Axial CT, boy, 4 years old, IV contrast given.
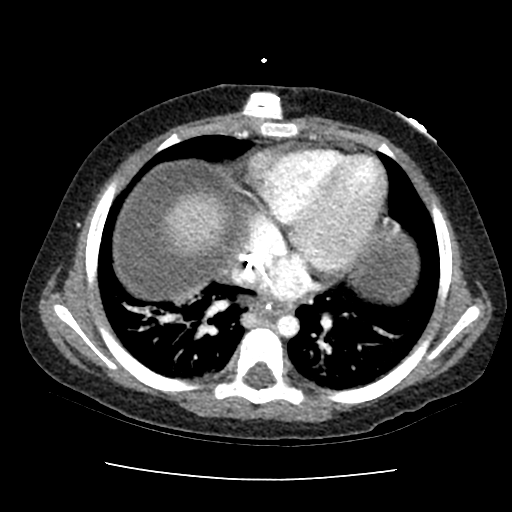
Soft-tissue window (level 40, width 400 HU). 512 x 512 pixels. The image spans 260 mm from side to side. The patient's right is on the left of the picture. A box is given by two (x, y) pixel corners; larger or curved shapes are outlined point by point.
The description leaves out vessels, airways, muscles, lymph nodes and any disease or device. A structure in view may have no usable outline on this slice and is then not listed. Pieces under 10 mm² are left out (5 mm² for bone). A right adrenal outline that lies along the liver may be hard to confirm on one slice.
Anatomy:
| Organ or tissue | Where |
|---|---|
| Right lung | outline (113, 216) (109, 238) (109, 262) (113, 275) (124, 294) (120, 300) (117, 295) (113, 297) (127, 311) (138, 314) (141, 322) (136, 327) (126, 327) (123, 331) (137, 334) (144, 332) (147, 336) (147, 343) (154, 346) (162, 341) (159, 335) (151, 337) (149, 330) (157, 326) (166, 328) (182, 325) (184, 327) (169, 345) (174, 346) (184, 334) (188, 331) (191, 333) (194, 349) (187, 359) (189, 366) (184, 371) (176, 366) (186, 349) (184, 345) (171, 358) (170, 368) (163, 369) (158, 367) (152, 359) (146, 356) (139, 357) (133, 353) (124, 344) (110, 322) (102, 299) (98, 273) (102, 237) (108, 221); outline (199, 136) (227, 137) (232, 140) (244, 142) (247, 146) (234, 155) (229, 157) (224, 154) (218, 159) (191, 156) (175, 157) (172, 159) (157, 161) (153, 164) (152, 163) (154, 158) (163, 150); outline (233, 305) (235, 305) (237, 308) (237, 316) (236, 319) (228, 326) (227, 331) (230, 332) (237, 325) (242, 328) (243, 331) (239, 340) (232, 352) (225, 357) (225, 362) (221, 366) (214, 366) (208, 363) (203, 366) (201, 365) (200, 368) (197, 369) (196, 367) (200, 359) (197, 351) (199, 347) (198, 343) (205, 336) (214, 338) (222, 332) (220, 326) (214, 319) (215, 316) (225, 312); (200, 299)-(207, 306); (207, 284)-(235, 297) |
| Liver | outline (198, 188) (213, 190) (227, 201) (231, 211) (230, 228) (226, 240) (212, 252) (198, 258) (184, 258) (162, 247) (157, 235) (157, 224) (164, 210) (177, 196) (187, 190) |
| Heart | outline (296, 139) (347, 143) (368, 150) (383, 168) (387, 190) (370, 237) (354, 262) (328, 288) (305, 301) (289, 305) (271, 295) (236, 284) (232, 271) (248, 221) (243, 191) (246, 162) (265, 146) |
| Spinal canal | (249, 366)-(269, 386) |
| Esophagus | (250, 298)-(281, 322) |
| Left lung | outline (381, 155) (390, 158) (405, 173) (429, 215) (439, 259) (437, 289) (427, 321) (407, 352) (396, 357) (384, 369) (377, 364) (369, 380) (341, 387) (328, 381) (331, 368) (327, 361) (338, 357) (335, 353) (338, 345) (333, 330) (335, 324) (341, 320) (346, 324) (365, 325) (389, 341) (387, 349) (391, 356) (395, 343) (406, 334) (388, 331) (367, 314) (405, 306) (414, 297) (422, 279) (423, 259) (418, 238) (390, 213) (390, 180) with a hole (362, 332) (368, 341) (385, 340) (382, 347) (367, 352) (363, 362) (353, 349) (355, 336); (335, 301)-(346, 311) |
| Bones | outline (56, 305) (63, 306) (67, 309) (86, 337) (106, 358) (115, 365) (114, 368) (109, 367) (85, 342) (83, 338) (71, 326) (58, 316) (54, 309) (54, 306); outline (112, 185) (114, 186) (114, 192) (101, 230) (95, 270) (92, 277) (93, 278) (90, 281) (88, 278) (88, 273) (86, 271) (85, 261) (87, 235) (91, 219) (96, 208) (105, 192); outline (101, 328) (107, 332) (125, 352) (150, 371) (165, 378) (177, 380) (187, 386) (194, 387) (191, 389) (179, 391) (168, 391) (152, 387) (140, 381) (128, 371) (110, 351) (102, 335) (100, 329); (158, 134)-(178, 149); outline (257, 328) (268, 329) (279, 340) (282, 381) (288, 388) (293, 388) (301, 393) (303, 397) (299, 403) (281, 398) (263, 403) (254, 403) (237, 395) (216, 397) (215, 389) (217, 386) (221, 384) (229, 385) (235, 381) (242, 341) (248, 333) with a hole (259, 360) (267, 364) (277, 380) (277, 383) (271, 388) (255, 390) (241, 381) (241, 377) (248, 368); (261, 123)-(296, 136); outline (425, 342) (427, 342) (425, 351) (416, 365) (398, 383) (381, 395) (369, 400) (354, 403) (340, 402) (331, 398) (331, 396) (337, 393) (362, 388) (380, 380) (401, 365); (379, 144)-(392, 155); outline (473, 306) (476, 307) (478, 310) (477, 316) (463, 327) (434, 357) (429, 359) (428, 357) (430, 354) (445, 339) (465, 312); outline (435, 207) (439, 211) (445, 222) (450, 239) (450, 246) (452, 252) (451, 278) (444, 296) (442, 295) (440, 284) (440, 252) (433, 214) (433, 210) |
| Skin surface | outline (225, 84) (313, 87) (356, 96) (398, 112) (407, 123) (423, 133) (426, 131) (437, 142) (469, 189) (506, 291) (505, 311) (492, 351) (480, 374) (468, 386) (365, 433) (327, 439) (259, 441) (187, 433) (131, 419) (65, 387) (36, 362) (22, 334) (22, 295) (58, 207) (83, 161) (104, 137) (136, 114) (171, 98) |